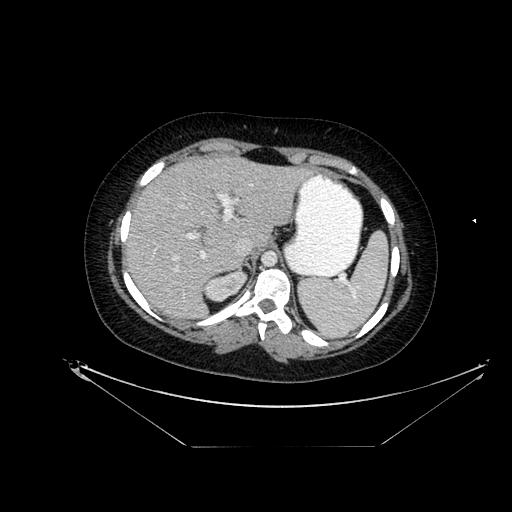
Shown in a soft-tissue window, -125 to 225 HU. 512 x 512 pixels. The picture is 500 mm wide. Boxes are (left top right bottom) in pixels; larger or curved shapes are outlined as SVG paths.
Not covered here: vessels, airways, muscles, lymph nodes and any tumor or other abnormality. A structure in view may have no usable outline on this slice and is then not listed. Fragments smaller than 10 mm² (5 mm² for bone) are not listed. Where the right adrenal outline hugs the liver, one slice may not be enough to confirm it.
Transverse CT slice, 16-year-old girl, IV and oral contrast given.
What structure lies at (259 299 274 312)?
Spinal canal.
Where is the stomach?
Outline M319 173L340 181L353 193L362 207V227L356 255L347 268L331 276L300 275L289 268L282 245L296 229L294 211L300 184Z.
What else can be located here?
- Liver: outline M214 157H241L270 166L304 167L313 173L303 178L295 189L289 222L276 225L272 229L271 240L246 255L237 267L218 273L205 282L201 296L208 314L196 319L170 317L146 299L130 274L126 244L132 210L142 190L165 168L186 159Z
- Spleen: outline M376 230L385 234L388 248L387 272L381 295L372 312L358 327L341 337L328 338L318 330L302 308L297 294V283L309 277L349 280L368 245L370 235Z
- Right adrenal gland: outline M248 256L247 262L251 268V273L249 268L245 265L242 267L241 270L238 269L244 263Z
- Right kidney: (204 271 247 301)
- Skeleton: (120 212 130 241); outline M125 273L130 277L134 285L143 296L148 304L149 309L159 319L147 312L132 296L124 281Z; outline M159 163L163 164L160 171L147 183L142 184L140 182L144 174L151 167Z; outline M265 270H279L287 278L289 295L283 307L284 313L291 322V327L287 333L282 332L273 320L266 321L254 311L243 315L233 313L214 324H200V322L238 301L247 291L249 294L246 301H249L255 295L254 289L258 276Z with a hole M262 299L271 300L274 303L275 309L265 314L257 305Z; (258 322 266 339); outline M305 330H308L315 334L321 338L326 344L322 346H316L308 343L302 335V332Z; (350 168 355 173); outline M384 303L387 304V306L381 318L365 333L357 337L363 326Z; outline M382 199H384L389 204L393 211V223H390L384 215L380 204Z; (391 247 399 275)
- Outer skin contour: outline M198 112L320 118L339 122L377 141L403 167L421 194L431 217L437 245V278L427 316L402 350L379 365L341 377L310 383H264L203 373L168 363L130 347L106 327L92 301L84 266V232L92 199L109 170L139 140L171 120Z